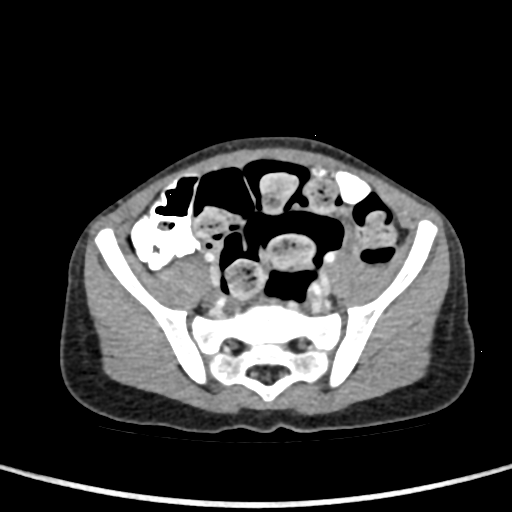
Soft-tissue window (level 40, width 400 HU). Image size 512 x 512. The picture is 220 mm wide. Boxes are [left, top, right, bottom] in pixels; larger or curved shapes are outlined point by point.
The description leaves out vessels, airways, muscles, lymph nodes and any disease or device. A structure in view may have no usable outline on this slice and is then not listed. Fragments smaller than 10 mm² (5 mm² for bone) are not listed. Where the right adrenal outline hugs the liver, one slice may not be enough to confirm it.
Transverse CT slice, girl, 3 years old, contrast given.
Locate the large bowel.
Outline 258,157 300,163 307,166 315,177 335,180 341,199 348,204 357,203 375,190 396,219 399,252 395,261 387,267 372,269 360,265 345,250 329,251 323,257 321,271 306,303 288,305 246,303 226,298 219,290 217,266 211,251 200,248 158,271 148,269 139,260 132,243 131,229 174,177 194,172 199,176 213,168 238,165; area 47.3 cm².
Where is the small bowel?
Outline 312,166 321,166 343,170 357,176 368,183 371,186 371,189 353,203 345,201 342,197 338,181 334,177 315,175 311,169; area 1.8 cm².
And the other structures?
- Bone: outline 423,221 435,227 427,256 414,278 382,311 347,376 334,384 328,367 317,378 295,381 271,399 242,384 219,380 210,369 213,357 208,353 201,357 204,379 193,379 178,360 157,320 115,276 96,243 101,231 110,230 141,286 163,306 181,310 188,326 197,318 224,320 258,306 278,306 314,318 336,315 343,332 349,310 375,300 395,279 with a hole 299,336 309,338 315,348 302,355 283,349 282,345 287,340 with a hole 228,337 246,342 248,350 236,358 223,355 219,346 with a hole 257,363 278,363 286,366 289,373 267,386 246,375 246,370
- Body surface (skin): outline 266,136 307,138 348,152 424,198 449,221 463,252 475,348 467,384 452,403 429,415 387,425 321,433 188,433 122,423 91,411 70,392 60,367 60,330 68,270 80,235 105,208 175,162 215,144